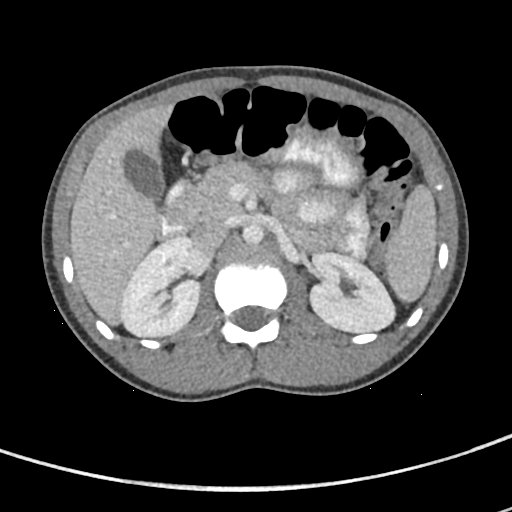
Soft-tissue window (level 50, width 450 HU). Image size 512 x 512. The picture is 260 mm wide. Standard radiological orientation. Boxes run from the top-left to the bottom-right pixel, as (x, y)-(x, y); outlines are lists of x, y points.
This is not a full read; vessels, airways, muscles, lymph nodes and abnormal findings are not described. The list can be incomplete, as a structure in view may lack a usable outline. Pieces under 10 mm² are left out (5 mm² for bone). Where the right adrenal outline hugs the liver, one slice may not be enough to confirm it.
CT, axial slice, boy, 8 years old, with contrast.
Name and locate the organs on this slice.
[{"structure": "spinal canal", "location": ["(236, 306)-(265, 331)"]},
{"structure": "liver", "location": ["outline (164, 104) (171, 104) (172, 109) (158, 138) (161, 161) (141, 148) (127, 149) (120, 159) (124, 179) (155, 207) (156, 215) (153, 242) (125, 281) (119, 304) (120, 323) (112, 325) (93, 309) (76, 276) (71, 243) (74, 202) (88, 165) (105, 137) (126, 119)"]},
{"structure": "gallbladder", "location": ["(122, 150)-(164, 203)"]},
{"structure": "spleen", "location": ["outline (422, 183) (428, 187) (435, 208) (434, 259) (429, 280) (422, 294) (412, 302) (403, 302) (395, 294) (388, 279) (386, 257) (390, 237) (400, 226) (406, 202) (413, 189)"]},
{"structure": "stomach", "location": ["outline (295, 125) (302, 125) (316, 132) (330, 130) (351, 142) (362, 171) (360, 186) (356, 189) (327, 187) (320, 182) (319, 173) (314, 168) (260, 163) (259, 159) (270, 149) (282, 148) (289, 141) (291, 135) (288, 129)"]},
{"structure": "pancreas", "location": ["outline (229, 163) (241, 163) (247, 166) (265, 186) (265, 194) (262, 197) (258, 193) (249, 195) (243, 183) (232, 183) (227, 189) (227, 194) (240, 204) (242, 211) (226, 220) (221, 227) (191, 229) (177, 221) (174, 216) (178, 207) (186, 196) (205, 179) (207, 172) (212, 168)"]},
{"structure": "duodenum", "location": ["outline (181, 178) (186, 178) (190, 180) (193, 186) (177, 205) (173, 213) (172, 219) (175, 222) (184, 225) (187, 228) (187, 231) (182, 235) (170, 237) (159, 241) (157, 238) (157, 221) (163, 208) (164, 198) (170, 188)"]},
{"structure": "small intestine", "location": ["outline (264, 167) (305, 168) (317, 174) (317, 183) (323, 188) (336, 191) (361, 189) (369, 227) (364, 260) (333, 249) (308, 252) (297, 247) (265, 202) (269, 190) (259, 174)"]},
{"structure": "large intestine", "location": ["outline (251, 85) (273, 86) (367, 108) (386, 118) (406, 139) (414, 155) (414, 172) (398, 224) (387, 239) (383, 266) (385, 279) (370, 266) (368, 260) (372, 229) (366, 205) (365, 176) (356, 154) (356, 145) (335, 129) (317, 130) (301, 122) (294, 123) (287, 127) (288, 138) (284, 144) (270, 147) (255, 158) (240, 153) (215, 155) (205, 149) (194, 154) (170, 135) (167, 123) (178, 100)"]},
{"structure": "right kidney", "location": ["outline (182, 236) (190, 238) (199, 250) (201, 266) (197, 272) (185, 273) (158, 290) (154, 294) (153, 304) (157, 309) (163, 308) (171, 302) (172, 291) (180, 282) (193, 279) (200, 284) (193, 316) (181, 329) (166, 336) (135, 335) (125, 327) (121, 315) (126, 285) (152, 250) (169, 239)"]},
{"structure": "left kidney", "location": ["outline (324, 252) (336, 252) (354, 258) (379, 278) (395, 308) (396, 314) (391, 323) (374, 332) (351, 333) (329, 325) (316, 313) (309, 295) (312, 287) (321, 281) (321, 276) (312, 262) (312, 256)"]},
{"structure": "bones", "location": ["(64, 258)-(73, 280)", "(96, 322)-(112, 338)", "(143, 340)-(157, 347)", "outline (231, 264) (243, 264) (252, 267) (266, 265) (277, 269) (285, 282) (285, 296) (281, 303) (274, 309) (260, 305) (245, 305) (228, 314) (225, 313) (216, 298) (214, 287) (220, 271)", "outline (273, 320) (275, 320) (278, 324) (278, 330) (275, 337) (269, 341) (262, 341) (253, 346) (245, 342) (229, 341) (225, 337) (222, 330) (225, 324) (230, 322) (243, 330) (252, 332) (258, 330)", "(354, 334)-(374, 343)", "(408, 310)-(421, 325)", "(438, 245)-(447, 266)"]},
{"structure": "skin surface", "location": ["outline (219, 66) (307, 66) (349, 76) (409, 105) (429, 124) (443, 145) (457, 175) (467, 213) (468, 252) (464, 276) (451, 307) (428, 339) (409, 359) (381, 379) (358, 389) (330, 395) (251, 389) (203, 401) (170, 400) (142, 391) (108, 370) (79, 341) (56, 306) (42, 259) (42, 220) (53, 176) (74, 135) (98, 111) (135, 90) (181, 72)"]}]